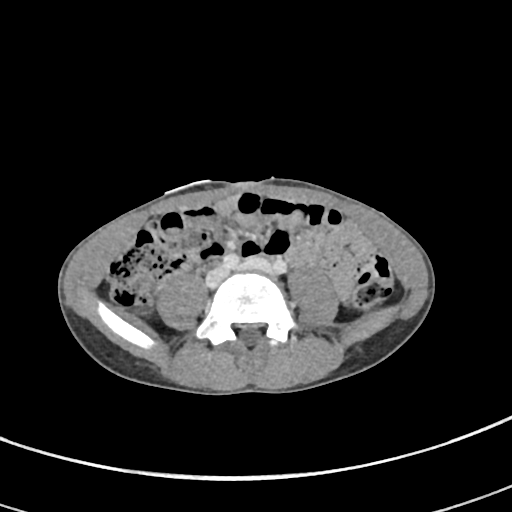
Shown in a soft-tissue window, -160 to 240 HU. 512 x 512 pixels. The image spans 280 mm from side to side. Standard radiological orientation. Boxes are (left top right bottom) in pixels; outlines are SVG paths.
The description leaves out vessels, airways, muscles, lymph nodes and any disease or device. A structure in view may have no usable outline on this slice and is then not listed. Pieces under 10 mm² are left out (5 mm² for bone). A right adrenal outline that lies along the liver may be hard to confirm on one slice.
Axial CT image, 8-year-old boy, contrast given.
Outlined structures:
- Small intestine: outline M242 190L339 208L385 255L393 271L394 282L380 279L365 267L358 272L349 303L345 306L326 273L295 268L283 257L245 258L237 252H228L207 273L199 274L193 270L194 263L187 252L161 243L145 224L163 213L213 204Z
- Large intestine: outline M144 226L151 230L157 241L165 248L187 254L192 266L162 281L152 294L150 308H122L115 305L108 297L105 271L111 259Z; (352 269 393 310)
- Skeleton: outline M100 305H103L119 318L145 334L151 340V344L147 347H143L129 341L115 332L100 315Z; outline M236 274H257L267 278L277 287L293 323L285 340L278 341L269 337L268 325L262 321L233 322L230 327L234 338L220 343H214L209 338L197 334L210 311L219 287Z
- Outer skin contour: outline M270 178L308 182L362 202L396 222L419 243L433 270V298L421 324L398 349L364 371L300 391L204 395L126 379L104 368L82 348L66 323L58 299L60 270L79 242L117 216L185 184L202 180L247 183Z